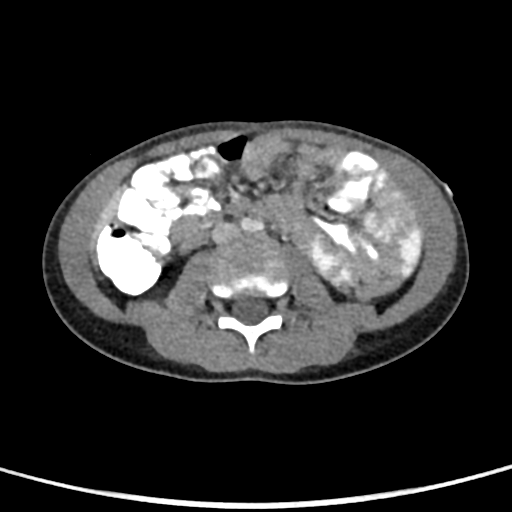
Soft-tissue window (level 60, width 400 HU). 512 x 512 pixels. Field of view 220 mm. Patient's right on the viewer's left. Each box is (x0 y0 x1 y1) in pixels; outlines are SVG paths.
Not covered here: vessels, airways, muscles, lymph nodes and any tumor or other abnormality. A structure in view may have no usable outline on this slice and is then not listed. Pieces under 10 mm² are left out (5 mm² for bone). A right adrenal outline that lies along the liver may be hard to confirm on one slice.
Pediatric CT, axial slice, 2 y, male, contrast given.
On this slice:
| Label | Position |
|---|---|
| Liver | outline M124 184H126V187L121 194L117 208L110 220L103 226L99 232L95 242V256L97 264L96 270L92 264L89 255V245L92 233L98 218L106 207L113 193Z |
| Large intestine | outline M115 219L145 233L165 234L170 241L171 247L163 256L157 280L138 295H130L117 288L112 279L100 269L96 245L102 230Z; (130 160 179 209); outline M394 276H399L401 279V283L399 289L393 293L374 297L367 302L360 301L354 293V291L362 285L380 282Z |
| Small intestine | outline M240 133L277 135L357 150L373 157L399 187L419 223L422 246L414 270L404 280L395 274L360 283L353 288L351 295H347L320 274L282 228L259 217L226 212V205L237 202L241 197L256 201L288 193L299 171L298 156L293 152L277 154L269 174L257 181H250L243 168L234 164L227 168L220 185L202 178L195 179L193 184L215 193L223 210L216 221L198 225L211 229L207 244L183 257L165 263L166 255L172 249L170 237L165 232L141 229L116 215L128 189L155 210L174 209L181 198L168 187L172 177L170 158Z with a hole M318 165L335 169L324 181L328 205L343 213L359 216L362 222L358 228L327 222L306 210L304 184Z |
| Skeleton | (213 285 232 297); outline M275 315H279L281 317L280 326L278 328L269 329L261 333L255 340L253 345V351H250L248 341L241 332L233 328H221L218 325V320L221 317H232L246 326H254L259 324L266 318Z; outline M252 276H263L271 284L284 282L286 284V289L280 295L271 296L268 295L264 290L259 289L255 285L251 287L246 286L239 289H236L234 287L235 282L243 278H248Z |
| Outer skin contour | outline M270 120L318 121L357 130L408 152L443 181L453 196L463 223L468 248V276L457 307L440 330L416 349L378 368L334 381L299 385L255 381L198 382L159 375L116 361L76 336L50 301L42 267L48 227L74 186L109 158L158 134L198 123Z |